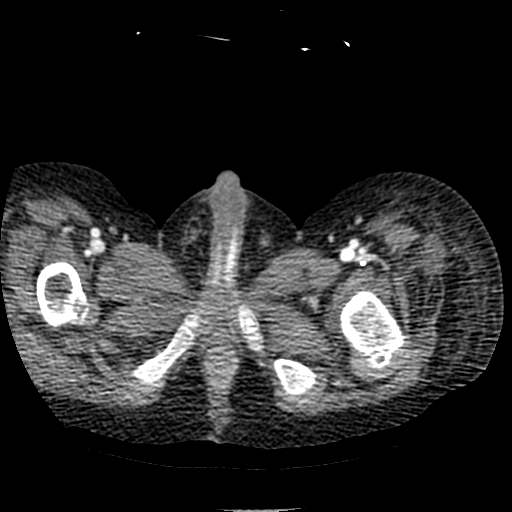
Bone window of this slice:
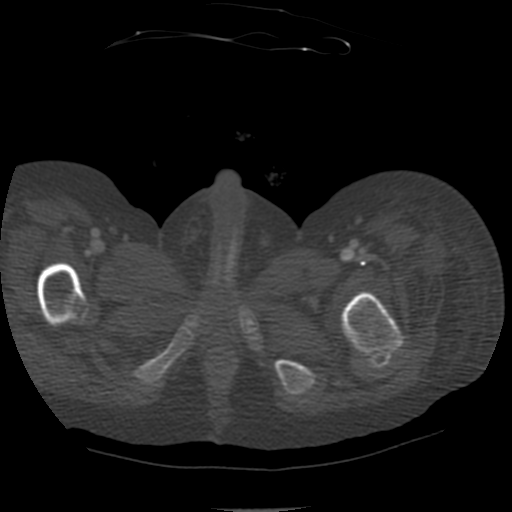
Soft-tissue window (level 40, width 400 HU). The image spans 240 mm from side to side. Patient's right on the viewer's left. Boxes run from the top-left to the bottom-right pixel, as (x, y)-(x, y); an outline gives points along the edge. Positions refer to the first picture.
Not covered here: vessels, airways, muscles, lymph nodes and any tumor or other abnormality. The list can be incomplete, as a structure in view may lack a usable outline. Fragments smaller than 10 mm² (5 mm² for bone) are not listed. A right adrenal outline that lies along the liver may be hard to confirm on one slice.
Axial CT image, male, 4 years old, IV contrast given.
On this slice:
| Label | Position |
|---|---|
| Rectum | outline (215, 347) (229, 347) (233, 349) (237, 356) (237, 368) (232, 380) (227, 386) (217, 389) (214, 388) (209, 382) (204, 367) (204, 359) (206, 354) |
| Right proximal femur | outline (56, 263) (65, 263) (71, 266) (78, 275) (88, 304) (87, 313) (79, 323) (73, 321) (66, 321) (56, 325) (50, 323) (46, 320) (40, 309) (37, 298) (38, 277) (43, 269) |
| Left proximal femur | outline (361, 292) (372, 293) (377, 297) (403, 337) (401, 345) (391, 352) (389, 362) (380, 367) (373, 367) (370, 364) (369, 357) (355, 349) (342, 330) (341, 312) (346, 303) |
| Other bones | outline (190, 316) (195, 316) (196, 324) (189, 329) (193, 335) (186, 348) (154, 381) (145, 382) (137, 377) (133, 373) (134, 371) (148, 360) (154, 358) (164, 351) (171, 342) (177, 330); outline (245, 308) (248, 309) (254, 315) (259, 325) (258, 331) (262, 337) (261, 344) (263, 346) (259, 351) (249, 347) (248, 334) (240, 325) (240, 311); outline (280, 359) (290, 360) (306, 367) (314, 375) (313, 383) (301, 393) (288, 393) (285, 390) (274, 366) (274, 363) |
| Skin surface | outline (42, 161) (69, 162) (91, 168) (107, 178) (133, 205) (154, 217) (166, 216) (223, 175) (234, 176) (295, 218) (307, 216) (344, 188) (376, 174) (407, 171) (435, 178) (458, 192) (471, 205) (497, 253) (503, 283) (503, 313) (491, 354) (475, 378) (444, 395) (413, 418) (388, 429) (320, 445) (263, 449) (203, 441) (139, 444) (72, 426) (53, 411) (33, 381) (1, 303) (1, 209) (17, 172) (28, 164) |